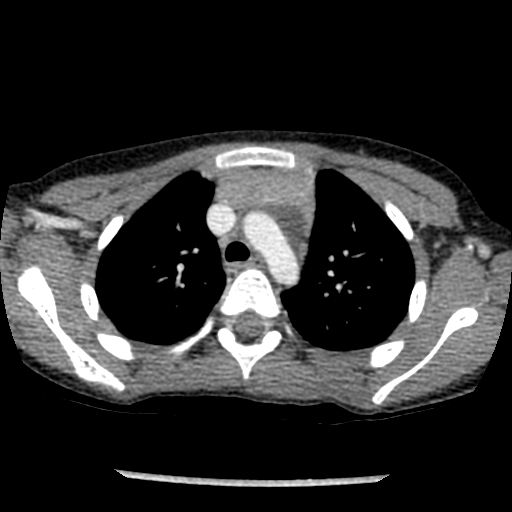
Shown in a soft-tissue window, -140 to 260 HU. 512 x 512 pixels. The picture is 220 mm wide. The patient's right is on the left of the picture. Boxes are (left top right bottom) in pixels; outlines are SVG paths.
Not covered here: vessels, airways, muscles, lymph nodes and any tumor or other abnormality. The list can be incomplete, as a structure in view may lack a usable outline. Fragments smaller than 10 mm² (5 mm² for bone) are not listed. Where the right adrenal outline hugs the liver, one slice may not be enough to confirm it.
CT, axial slice, 4-year-old girl, IV and oral contrast given.
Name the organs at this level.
Spinal canal, right lung, left lung, thymus and esophagus.
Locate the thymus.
Outline M254 165L300 168L310 171L314 179L315 200L309 212L293 206L239 208L221 202L217 196L220 175L232 168Z.
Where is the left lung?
Outline M324 171L341 175L371 200L399 232L413 263V283L403 316L384 338L363 347L330 349L311 342L295 327L282 300L284 293L300 283L308 265L318 207L317 178Z with a hole M344 248L352 253H366L357 259L345 258L341 254Z with a hole M344 279L348 281L346 286L353 291L351 294L345 290L338 294L333 287Z.
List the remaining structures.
- Spinal canal: (236 314 261 338)
- Right lung: outline M188 173L197 174L213 186L205 210V225L217 244L225 282L202 323L191 333L169 343L135 339L122 332L102 307L96 291L100 260L115 236L142 207L175 179Z with a hole M180 261L185 265L182 277L185 286L176 289L173 286L175 265Z
- Esophagus: (245 256 264 269)
- Bones: outline M33 266L40 271L51 290L60 328L97 364L111 373L124 386L123 389H117L100 381L85 379L76 372V368L59 339L31 303L20 294L18 279L24 273V270Z; (81 284 98 319); (98 216 122 248); (98 333 131 359); outline M209 321L211 322V326L204 335L199 337L187 347L183 349H176L197 336Z; (216 147 294 167); outline M223 328L229 330L233 334L235 342L242 346H252L255 344H260L267 332L276 331L280 334L281 337L272 350L265 353L255 361L249 370L247 375L248 376L245 378L242 368L236 358L222 345L219 340L218 332Z; (221 270 279 316); (372 341 402 367); outline M462 308H473L477 312V317L475 321L467 326H463L454 330L444 340L435 353L421 367L414 373L397 383L379 403H376L373 400L375 394L384 385L401 376L422 361L437 344L444 331L447 321L457 310Z; (386 204 413 238); (409 281 426 321)
- Skin surface: outline M240 129L346 133L414 150L452 170L483 208L510 228V305L490 357L468 391L416 411L381 415L356 414L326 405H273L223 397L162 398L120 405L69 391L44 378L27 364L1 306V207L11 191L57 166L91 154L186 135Z